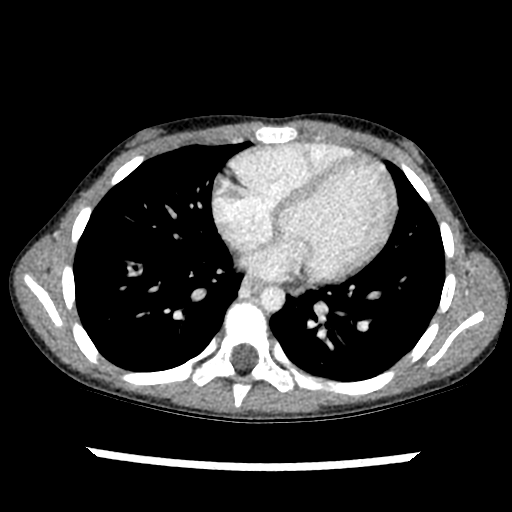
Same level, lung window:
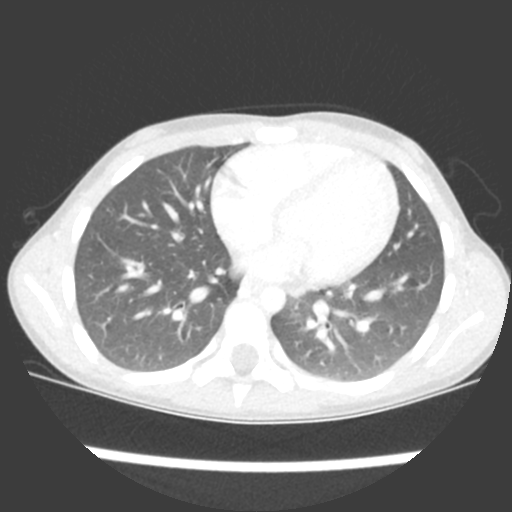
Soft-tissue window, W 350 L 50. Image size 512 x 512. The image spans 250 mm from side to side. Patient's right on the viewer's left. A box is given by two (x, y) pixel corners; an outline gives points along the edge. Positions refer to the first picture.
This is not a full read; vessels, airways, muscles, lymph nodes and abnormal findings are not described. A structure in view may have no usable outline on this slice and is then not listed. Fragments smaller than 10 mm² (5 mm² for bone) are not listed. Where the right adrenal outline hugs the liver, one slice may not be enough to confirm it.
CT, axial slice, girl, 4 years old, with intravenous contrast.
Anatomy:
| Structure | Location |
|---|---|
| Vertebral canal | (229, 343)-(258, 369) |
| Right lung | outline (236, 144) (242, 147) (213, 177) (209, 197) (213, 224) (231, 258) (231, 273) (240, 278) (237, 292) (226, 307) (219, 328) (196, 355) (178, 365) (152, 371) (117, 365) (100, 352) (88, 334) (76, 303) (74, 260) (92, 213) (117, 184) (147, 160) (188, 146) with a hole (196, 199) (202, 202) (201, 210) (195, 206) (191, 210) (188, 207) with a hole (165, 203) (178, 214) (176, 220) (168, 214) (163, 206) with a hole (124, 259) (143, 263) (144, 275) (127, 278) with a hole (159, 280) (162, 283) (160, 288) (148, 294) (146, 290) with a hole (202, 286) (208, 289) (207, 295) (200, 302) (192, 303) (190, 292) with a hole (168, 306) (174, 309) (183, 307) (185, 321) (181, 323) (172, 320) (168, 314) (162, 314) (161, 310) |
| Left lung | outline (389, 165) (403, 173) (428, 207) (439, 229) (444, 268) (439, 301) (415, 344) (375, 375) (342, 379) (313, 373) (286, 354) (272, 331) (270, 319) (288, 298) (298, 298) (311, 290) (345, 284) (346, 294) (352, 295) (356, 286) (350, 280) (383, 249) (400, 208) with a hole (375, 289) (381, 290) (382, 295) (376, 300) (367, 300) (365, 296) with a hole (319, 299) (330, 308) (327, 327) (333, 350) (315, 336) (314, 330) (305, 326) (306, 320) (314, 316) (312, 305) with a hole (365, 318) (372, 320) (369, 329) (359, 332) (354, 324) |
| Heart | outline (304, 139) (345, 144) (377, 156) (395, 188) (396, 216) (381, 249) (356, 273) (334, 284) (292, 290) (266, 281) (237, 264) (216, 227) (211, 198) (217, 174) (239, 152) (257, 144) |
| Esophagus | (245, 276)-(267, 297) |
| Right nipple area | outline (151, 127) (162, 128) (167, 132) (142, 143) (130, 147) (124, 147) (125, 144) (137, 132) |
| Left nipple area | (397, 139)-(424, 163) |
| Bone | outline (26, 275) (29, 276) (47, 293) (62, 322) (61, 325) (57, 326) (54, 323) (43, 304) (26, 283) (24, 279); (61, 267)-(74, 308); (71, 208)-(90, 241); outline (76, 324) (84, 330) (97, 351) (95, 362) (90, 361) (76, 343) (73, 334) (73, 327); (112, 156)-(142, 183); outline (213, 340) (215, 340) (215, 348) (207, 355) (193, 362) (191, 365) (191, 371) (189, 375) (183, 380) (162, 384) (158, 383) (142, 385) (134, 384) (124, 379) (124, 376) (127, 374) (158, 372) (180, 366) (198, 356); outline (242, 303) (249, 303) (261, 312) (265, 322) (269, 356) (280, 369) (286, 371) (290, 376) (293, 384) (290, 389) (280, 391) (267, 380) (254, 377) (252, 371) (259, 361) (259, 355) (257, 349) (248, 342) (238, 343) (231, 348) (229, 361) (234, 372) (232, 374) (217, 375) (202, 385) (198, 385) (193, 380) (196, 371) (219, 351) (227, 335) (226, 321) (229, 311) (236, 304); (233, 384)-(249, 406); (256, 127)-(295, 142); (274, 343)-(288, 363); (291, 368)-(322, 389); outline (387, 372) (393, 373) (391, 379) (387, 383) (376, 390) (364, 394) (350, 395) (337, 392) (329, 388) (329, 383) (336, 384) (358, 382) (374, 378); outline (403, 164) (408, 167) (423, 182) (430, 196) (429, 201) (424, 199) (411, 183) (402, 167); outline (435, 323) (438, 326) (435, 337) (423, 354) (418, 359) (413, 361) (413, 356) (411, 354) (413, 349) (424, 333); outline (479, 311) (483, 312) (484, 315) (481, 321) (464, 328) (452, 340) (442, 356) (434, 364) (429, 366) (427, 364) (428, 360) (439, 351) (449, 335) (461, 323); (440, 223)-(454, 256); (440, 274)-(455, 311) |
| Body surface (skin) | outline (307, 113) (335, 113) (362, 118) (389, 128) (414, 143) (438, 171) (472, 230) (509, 274) (510, 301) (497, 338) (489, 354) (472, 372) (432, 395) (371, 413) (319, 421) (242, 423) (170, 413) (103, 395) (66, 375) (41, 352) (14, 309) (9, 287) (12, 266) (24, 246) (107, 153) (141, 130) (174, 120) (204, 115) (276, 117) |